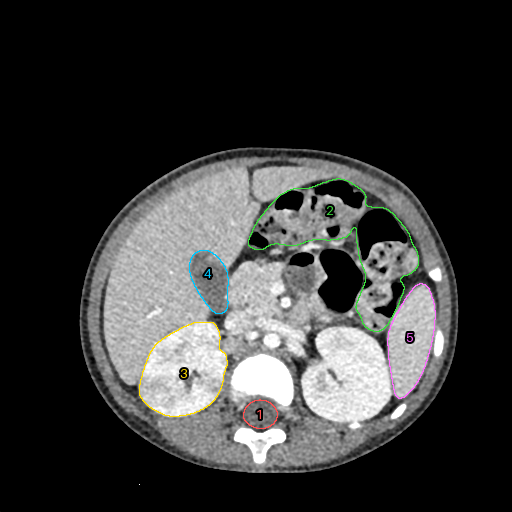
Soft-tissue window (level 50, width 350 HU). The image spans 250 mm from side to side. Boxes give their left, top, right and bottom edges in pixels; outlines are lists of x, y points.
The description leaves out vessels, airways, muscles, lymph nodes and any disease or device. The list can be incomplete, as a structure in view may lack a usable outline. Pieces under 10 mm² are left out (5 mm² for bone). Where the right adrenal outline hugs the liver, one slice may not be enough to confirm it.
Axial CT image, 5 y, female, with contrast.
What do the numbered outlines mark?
1: spinal canal
2: large intestine
3: right kidney
4: gallbladder
5: spleen
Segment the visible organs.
| Label | Position |
|---|---|
| Spinal canal | left=243, top=399, right=277, bottom=428 |
| Liver | outline (240, 167) (246, 169) (250, 184) (254, 172) (260, 168) (306, 167) (329, 175) (300, 182) (263, 201) (238, 256) (230, 265) (208, 248) (199, 248) (191, 253) (187, 260) (187, 274) (209, 315) (180, 325) (159, 337) (151, 346) (137, 381) (127, 384) (110, 361) (104, 327) (108, 283) (120, 252) (139, 225) (169, 197) (192, 184) |
| Gallbladder | left=189, top=250, right=228, bottom=313 |
| Spleen | outline (419, 283) (429, 288) (433, 299) (435, 310) (433, 336) (425, 366) (418, 381) (404, 397) (398, 398) (394, 393) (389, 366) (388, 331) (404, 299) |
| Pancreas | left=246, top=262, right=282, bottom=316 |
| Duodenum | outline (244, 262) (253, 263) (252, 267) (245, 274) (246, 298) (242, 305) (238, 307) (232, 307) (229, 302) (229, 287) (231, 276); left=283, top=303, right=309, bottom=324 |
| Small intestine | outline (328, 246) (346, 250) (360, 267) (363, 281) (352, 307) (347, 312) (325, 321) (317, 321) (313, 318) (309, 306) (292, 292) (286, 278) (285, 261) (296, 252) (312, 252) |
| Large intestine | outline (336, 178) (360, 188) (368, 206) (383, 207) (392, 212) (409, 233) (417, 251) (418, 265) (400, 279) (404, 289) (399, 303) (388, 324) (379, 331) (365, 327) (355, 307) (365, 273) (358, 255) (354, 227) (346, 237) (338, 239) (313, 239) (297, 245) (275, 243) (263, 249) (248, 245) (257, 220) (280, 194) |
| Right kidney | outline (193, 322) (213, 322) (219, 331) (219, 348) (227, 360) (222, 385) (215, 399) (203, 409) (186, 415) (164, 415) (149, 407) (140, 397) (142, 371) (158, 341) |
| Left kidney | outline (332, 327) (352, 328) (368, 334) (378, 343) (385, 357) (390, 381) (389, 398) (377, 413) (366, 419) (328, 419) (314, 412) (304, 398) (302, 375) (311, 360) (320, 358) (316, 337) (322, 330) |
| Bones | left=231, top=354, right=293, bottom=406; outline (241, 427) (249, 428) (257, 433) (263, 433) (269, 429) (277, 428) (285, 434) (285, 439) (282, 442) (272, 444) (265, 452) (264, 460) (261, 463) (257, 463) (254, 460) (250, 448) (245, 443) (236, 441) (234, 439) (235, 433); left=391, top=404, right=405, bottom=418; left=429, top=268, right=440, bottom=280; left=434, top=331, right=443, bottom=355 |
| Skin surface | outline (242, 147) (328, 151) (355, 158) (389, 173) (418, 198) (451, 262) (458, 298) (457, 336) (451, 364) (439, 391) (421, 415) (401, 433) (341, 465) (305, 472) (252, 473) (206, 467) (176, 457) (141, 437) (113, 412) (98, 391) (84, 359) (80, 339) (82, 287) (92, 254) (110, 222) (137, 193) (174, 168) (208, 154) |